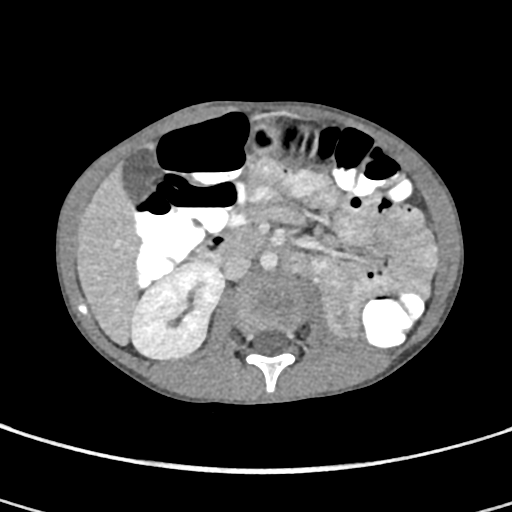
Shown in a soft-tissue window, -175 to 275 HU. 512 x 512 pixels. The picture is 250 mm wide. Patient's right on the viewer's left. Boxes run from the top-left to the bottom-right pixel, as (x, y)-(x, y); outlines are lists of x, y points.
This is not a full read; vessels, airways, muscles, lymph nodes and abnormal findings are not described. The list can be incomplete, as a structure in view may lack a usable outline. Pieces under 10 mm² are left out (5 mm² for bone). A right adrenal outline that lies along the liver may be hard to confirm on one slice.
Axial CT image, male, 5 years old, with contrast.
Anatomy:
Vertebral canal: (252, 330)-(287, 356)
Liver: outline (119, 162) (120, 187) (133, 210) (138, 237) (136, 296) (128, 326) (129, 340) (122, 345) (107, 335) (98, 323) (76, 266) (81, 219) (100, 185)
Gallbladder: (121, 145)-(159, 204)
Stomach: (251, 124)-(277, 155)
Pancreas: (226, 224)-(268, 257)
Duodenum: outline (215, 232) (226, 233) (229, 235) (233, 243) (233, 249) (226, 254) (222, 266) (218, 267) (212, 263) (205, 261) (188, 260) (188, 256) (201, 244) (202, 241) (207, 236); (272, 247)-(290, 259)
Small bowel: outline (268, 154) (286, 167) (324, 173) (344, 194) (368, 198) (379, 190) (395, 204) (409, 204) (419, 209) (438, 246) (437, 267) (428, 298) (416, 290) (379, 291) (371, 295) (361, 308) (363, 335) (360, 338) (344, 338) (330, 333) (325, 324) (319, 285) (309, 278) (284, 271) (281, 261) (287, 261) (296, 249) (348, 261) (360, 260) (361, 257) (350, 250) (319, 241) (312, 226) (259, 221) (227, 227) (230, 214) (240, 200) (238, 178) (254, 156)
Large bowel: outline (234, 109) (245, 110) (250, 115) (249, 146) (252, 156) (235, 180) (238, 199) (227, 216) (225, 227) (206, 235) (181, 263) (140, 292) (140, 238) (132, 207) (149, 194) (160, 173) (155, 154) (157, 139) (178, 126); outline (278, 116) (314, 125) (341, 122) (369, 132) (407, 171) (413, 185) (412, 195) (394, 202) (384, 191) (376, 189) (366, 197) (360, 197) (342, 191) (327, 170) (281, 163) (272, 155) (279, 147) (279, 132) (265, 121); outline (385, 291) (398, 293) (416, 292) (423, 299) (425, 307) (408, 330) (402, 343) (393, 347) (379, 348) (370, 344) (366, 339) (362, 311) (364, 305) (372, 296)
Right kidney: outline (190, 262) (214, 266) (225, 282) (207, 316) (202, 343) (191, 353) (177, 358) (157, 359) (143, 355) (135, 348) (130, 335) (131, 320) (140, 298) (161, 277)
Bone: (79, 305)-(86, 313); outline (284, 353) (291, 354) (294, 357) (294, 360) (292, 363) (288, 364) (281, 370) (276, 378) (273, 391) (269, 392) (266, 389) (266, 380) (261, 369) (255, 364) (248, 363) (246, 358) (250, 354) (274, 357)
Body surface (skin): outline (210, 102) (311, 102) (328, 106) (401, 139) (439, 175) (459, 218) (463, 241) (461, 278) (451, 308) (437, 332) (420, 351) (393, 372) (354, 391) (329, 397) (261, 405) (196, 403) (169, 397) (139, 383) (103, 357) (80, 332) (64, 301) (56, 269) (56, 228) (70, 189) (99, 156) (129, 136) (181, 110)